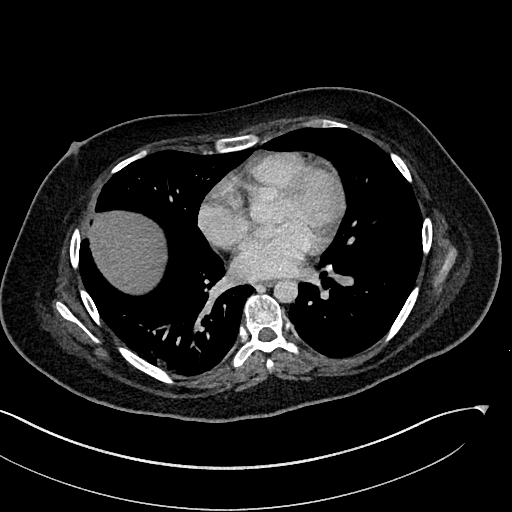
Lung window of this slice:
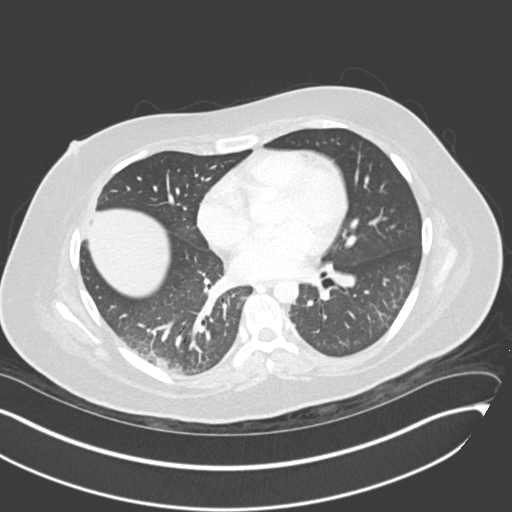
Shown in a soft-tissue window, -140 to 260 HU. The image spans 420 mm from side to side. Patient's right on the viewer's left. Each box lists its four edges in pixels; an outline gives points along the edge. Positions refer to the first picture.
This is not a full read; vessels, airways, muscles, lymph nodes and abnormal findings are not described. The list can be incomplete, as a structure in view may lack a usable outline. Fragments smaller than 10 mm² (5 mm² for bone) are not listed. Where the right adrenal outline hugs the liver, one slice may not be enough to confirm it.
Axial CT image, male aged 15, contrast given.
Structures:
Right lung at outline (164, 149) (201, 154) (252, 150) (207, 193) (199, 206) (197, 225) (222, 259) (225, 269) (222, 277) (208, 290) (207, 303) (210, 305) (220, 294) (235, 286) (249, 285) (253, 291) (243, 305) (237, 336) (231, 348) (211, 369) (191, 376) (150, 363) (121, 341) (101, 318) (79, 273) (80, 244) (86, 240) (96, 266) (120, 291) (141, 295) (160, 281) (168, 260) (162, 229) (140, 213) (97, 211) (96, 200) (112, 175) (130, 163); 142.9 cm². Liver at outline (118, 210) (139, 214) (151, 220) (165, 238) (163, 270) (156, 284) (145, 293) (130, 293) (113, 285) (98, 267) (90, 249) (89, 237) (96, 214); 34.1 cm². The heart is at outline (257, 151) (315, 154) (333, 167) (343, 190) (345, 209) (335, 233) (309, 270) (296, 279) (245, 280) (232, 274) (198, 225) (198, 213) (206, 195); 98.4 cm². Spinal canal at left=258, top=327, right=275, bottom=341. Left lung: outline (303, 128) (346, 128) (378, 146) (407, 181) (421, 215) (421, 261) (399, 312) (374, 343) (342, 357) (325, 355) (315, 349) (300, 336) (290, 320) (290, 306) (296, 302) (300, 284) (316, 286) (319, 298) (328, 300) (332, 288) (323, 287) (323, 276) (344, 288) (352, 286) (355, 281) (352, 275) (336, 271) (331, 263) (320, 262) (334, 241) (348, 209) (346, 190) (338, 168) (330, 159) (314, 151) (265, 147) (267, 142) with a hole (354, 219) (358, 222) (351, 228) (349, 225) with a hole (351, 235) (356, 240) (347, 246) (345, 241); 124.0 cm². Esophagus: left=265, top=280, right=274, bottom=286. Bones: outline (58, 302) (65, 306) (97, 341) (95, 341) (77, 323) (69, 319) (66, 319) (58, 309); left=70, top=230, right=80, bottom=266; outline (82, 291) (84, 291) (92, 300) (97, 310) (99, 323) (97, 323) (93, 319) (84, 305) (81, 296); outline (137, 155) (139, 156) (124, 165) (120, 169) (113, 172) (112, 171) (119, 163); outline (120, 348) (126, 349) (149, 364) (159, 368) (165, 373) (171, 381) (169, 383) (162, 381) (139, 369) (130, 363) (123, 356) (120, 351); left=217, top=135, right=256, bottom=151; outline (260, 293) (269, 296) (278, 305) (281, 315) (281, 335) (287, 344) (290, 343) (294, 345) (297, 350) (293, 352) (282, 347) (276, 347) (271, 351) (266, 352) (260, 349) (255, 349) (240, 365) (235, 366) (234, 358) (241, 348) (252, 338) (252, 334) (246, 324) (246, 304) (252, 296) with a hole (264, 326) (269, 326) (278, 336) (270, 342) (261, 342) (257, 338) (257, 334); left=240, top=328, right=245, bottom=337; left=266, top=360, right=273, bottom=367; left=322, top=120, right=345, bottom=126; outline (416, 288) (417, 295) (412, 308) (398, 330) (388, 339) (387, 338) (390, 333) (392, 325) (408, 297); outline (393, 154) (404, 163) (409, 172) (411, 179) (410, 180) (405, 177) (393, 161); left=422, top=219, right=432, bottom=252. Skin surface: outline (323, 86) (364, 90) (405, 108) (433, 134) (487, 205) (501, 246) (499, 280) (487, 312) (464, 340) (444, 353) (358, 393) (267, 417) (219, 423) (133, 413) (96, 403) (55, 382) (15, 349) (0, 324) (1, 275) (40, 185) (73, 144) (137, 118) (215, 112).